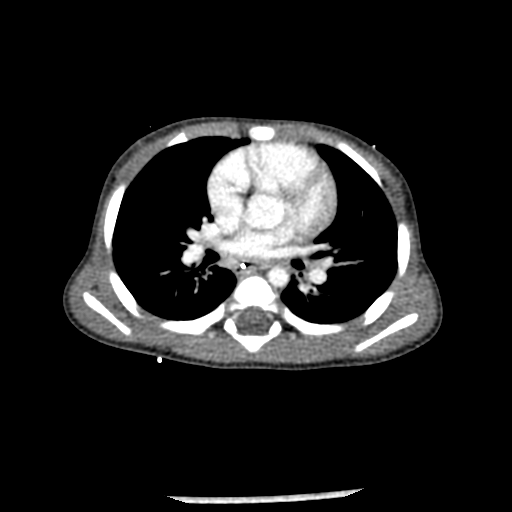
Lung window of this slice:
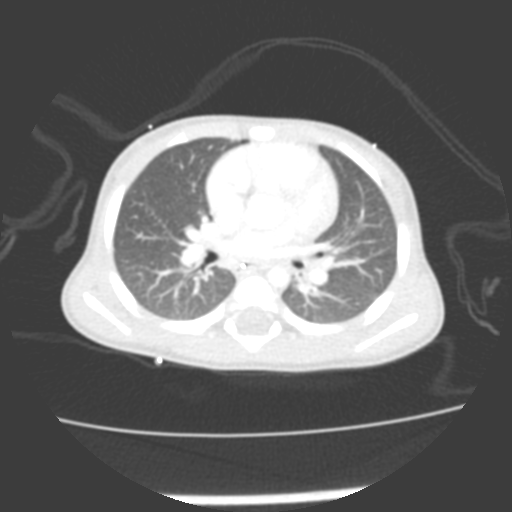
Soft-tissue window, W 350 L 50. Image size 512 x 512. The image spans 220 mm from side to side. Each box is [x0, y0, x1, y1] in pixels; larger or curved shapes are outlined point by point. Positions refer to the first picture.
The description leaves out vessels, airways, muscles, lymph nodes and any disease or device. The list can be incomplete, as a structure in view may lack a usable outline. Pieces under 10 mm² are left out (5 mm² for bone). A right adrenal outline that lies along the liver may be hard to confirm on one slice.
Axial CT, boy under 2 years old, with intravenous contrast.
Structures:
[{"structure": "spinal canal", "location": ["[238, 308, 267, 334]"]},
{"structure": "right lung", "location": ["outline 210,137 225,138 234,144 209,170 205,181 208,212 201,216 197,225 188,225 184,229 186,240 181,243 179,269 195,280 207,279 215,267 226,270 233,276 233,286 221,301 200,315 185,318 163,316 141,304 118,271 114,258 118,214 127,190 157,155 173,146"]},
{"structure": "left lung", "location": ["outline 324,148 340,152 372,179 385,197 396,227 396,266 386,288 358,314 331,322 305,319 282,298 290,285 305,295 316,294 327,280 338,252 321,238 338,210 338,186 321,154"]},
{"structure": "heart", "location": ["outline 258,142 309,146 324,161 335,185 336,208 331,220 300,249 285,257 229,253 222,247 214,226 208,192 208,180 213,169 235,148"]},
{"structure": "esophagus", "location": ["[233, 258, 265, 275]"]},
{"structure": "bones", "location": ["outline 85,292 87,292 95,298 117,320 128,328 129,333 124,333 114,323 92,308 84,299 83,295", "outline 121,186 123,187 123,192 115,218 113,230 111,233 109,246 107,246 104,237 105,215 113,194", "[110, 273, 138, 315]", "outline 222,304 224,308 222,316 218,320 210,324 200,333 194,334 177,332 168,329 162,325 166,322 196,320 213,312", "[169, 133, 186, 144]", "outline 228,319 231,319 233,321 236,333 241,336 265,336 269,333 270,328 275,322 279,324 280,330 276,335 263,343 258,349 255,351 250,351 225,329 224,325", "[231, 276, 276, 311]", "[252, 127, 275, 139]", "outline 285,309 287,309 294,316 305,322 319,325 338,326 340,329 334,332 322,334 304,333 286,319 284,316", "outline 341,143 345,144 352,149 376,171 379,178 379,182 338,146", "outline 413,313 416,314 417,317 415,321 409,325 389,333 361,350 356,349 356,347 361,343 377,335 398,320", "[365, 292, 392, 323]", "[398, 224, 409, 274]"]},
{"structure": "skin surface", "location": ["outline 198,118 303,120 346,132 380,152 399,171 411,194 421,247 441,300 441,319 435,332 416,349 387,361 303,371 218,369 192,365 113,347 83,333 68,316 64,292 88,244 110,171 140,139 171,124"]}]